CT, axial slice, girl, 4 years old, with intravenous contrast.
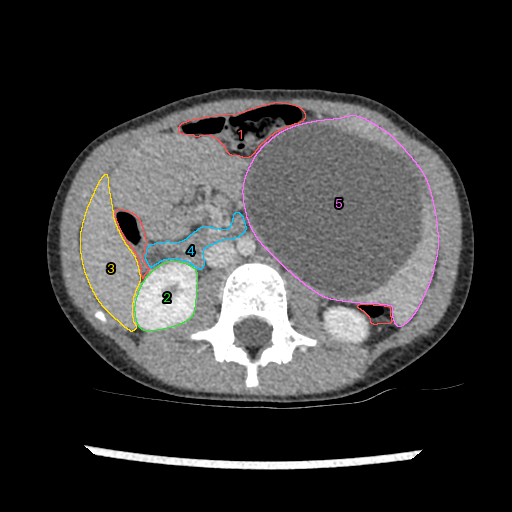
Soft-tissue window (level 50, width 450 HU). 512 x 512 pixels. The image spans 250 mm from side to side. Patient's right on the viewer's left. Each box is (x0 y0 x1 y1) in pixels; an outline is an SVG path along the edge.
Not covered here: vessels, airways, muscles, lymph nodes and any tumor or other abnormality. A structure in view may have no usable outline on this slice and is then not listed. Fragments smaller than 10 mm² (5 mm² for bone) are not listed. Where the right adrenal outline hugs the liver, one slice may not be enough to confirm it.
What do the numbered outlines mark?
1: large intestine
2: right kidney
3: liver
4: duodenum
5: spleen
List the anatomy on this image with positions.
| Organ or tissue | Where |
|---|---|
| Liver | outline M104 174L108 177L115 223L135 256L140 274L132 303V316L136 325L132 331L124 327L98 301L81 259L82 222L94 190Z |
| Spleen | outline M349 115L374 123L405 149L423 172L433 200L438 232L433 273L417 310L401 326L394 323L390 305L330 299L309 288L261 244L246 217L242 193L244 178L254 156L266 142L298 124Z |
| Duodenum | outline M235 212H239L243 216L246 226L245 231L238 237L223 239L206 247L203 250L204 265L201 269L187 261L175 258L164 259L151 267L148 265L145 254L150 244L166 241H181L202 226L227 229L231 224Z |
| Small intestine | outline M174 126H177L179 135L195 139L209 136L228 156L250 160L240 186L241 208L236 211L221 208L211 198L212 186L203 184L195 190L191 202L208 223L194 224L179 238L150 241L142 218L135 211L114 204L110 181L115 168L141 142L155 132Z |
| Large intestine | outline M117 209L127 210L135 214L139 218L143 227L146 239L143 260L149 268L143 278L141 276L138 258L123 236L116 221L114 213Z; outline M274 102L299 106L304 111L305 118L303 121L275 132L249 157L229 154L224 146L210 135L194 136L178 131L179 125L188 120L236 114Z; outline M358 304L389 306L392 321L390 323L373 324L370 322L369 317L357 307Z |
| Right kidney | outline M167 261H179L195 268L197 287L194 312L189 319L178 325L146 331L141 329L136 322L134 311L136 296L145 277Z |
| Left kidney | outline M331 305H344L351 307L359 310L367 317L370 331L365 341L359 343H343L330 338L325 333L322 320V311L325 307Z |
| Bones | (95 311 105 321); outline M250 263L265 264L278 273L284 281L290 326L316 343L297 345L286 363L270 361L263 366L258 364V383L248 387L245 365L236 361H217L212 344L206 339H193L191 335L217 323L226 280L236 268Z with a hole M242 313L264 315L274 328L273 345L264 350L255 363H251L242 349L233 343L234 319Z |
| Skin surface | outline M228 88L327 90L369 98L393 110L431 139L451 161L461 180L473 228L471 280L461 311L429 350L364 391L337 399L298 403L214 401L165 394L134 381L105 361L75 329L56 298L48 270V224L60 184L79 154L97 137L132 118L183 98Z |